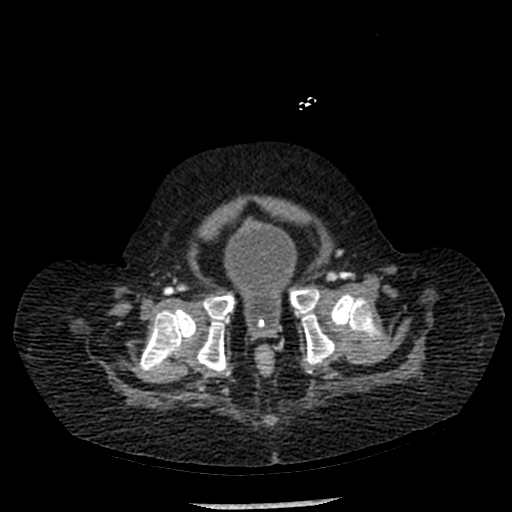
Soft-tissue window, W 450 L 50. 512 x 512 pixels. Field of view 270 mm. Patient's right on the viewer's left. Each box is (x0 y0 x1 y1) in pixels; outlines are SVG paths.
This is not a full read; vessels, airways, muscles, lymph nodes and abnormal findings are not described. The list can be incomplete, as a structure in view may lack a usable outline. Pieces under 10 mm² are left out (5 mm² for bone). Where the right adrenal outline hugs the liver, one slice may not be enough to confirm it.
Axial CT image, male aged 2, contrast-enhanced.
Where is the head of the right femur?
Outline M176 308L184 311L195 321L197 325L196 330L191 337H183L178 347H175L161 361L145 371L141 367V359L144 350L152 337L156 315L160 310L164 309L174 313Z.
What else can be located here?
- Bladder: outline M250 222H261L278 228L290 238L295 249V262L290 278L279 293L277 327L269 333H252L249 330L244 295L226 270L227 246L233 235Z
- Rectum: outline M266 343L271 347L274 354V371L273 374L268 378L263 377L259 372L253 355V351L257 346Z
- Head of the left femur: outline M344 294H349L354 298L360 296L369 304L371 308L372 321L374 325L385 336L384 337H375L365 332L352 331L347 323L336 324L332 320V310L340 297Z
- Remaining bones: outline M213 322H219L223 325L222 338L225 367L221 370L211 368L204 363H201L198 359V354L200 350L208 340V336L210 333L209 330Z; outline M226 295H230L233 298V306L231 310L222 319H216L212 317L204 306V302L210 298Z; outline M297 290H313L318 293V297L313 307L304 313H302L291 302V293Z; outline M311 314L315 317V321L321 333L333 344V350L323 357L320 361L315 363H310L307 359L308 344L302 319Z
- Body surface (skin): outline M253 141L289 142L329 160L360 192L386 237L398 248L406 251L449 248L462 253L479 267L497 294L502 317L495 344L477 383L454 414L431 427L360 451L294 465L230 468L173 463L121 453L78 437L46 402L18 349L14 320L24 290L42 269L60 260H115L123 252L158 186L172 169L204 150Z